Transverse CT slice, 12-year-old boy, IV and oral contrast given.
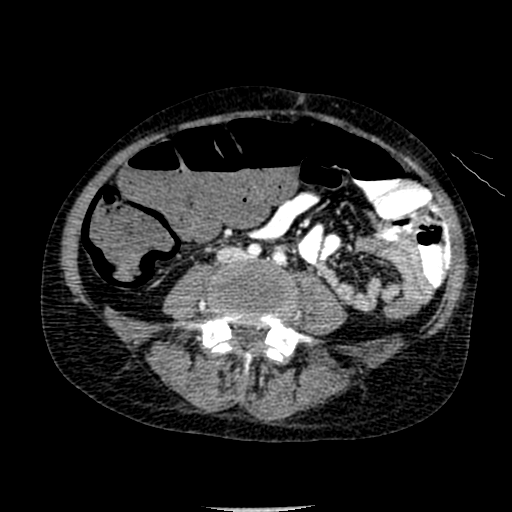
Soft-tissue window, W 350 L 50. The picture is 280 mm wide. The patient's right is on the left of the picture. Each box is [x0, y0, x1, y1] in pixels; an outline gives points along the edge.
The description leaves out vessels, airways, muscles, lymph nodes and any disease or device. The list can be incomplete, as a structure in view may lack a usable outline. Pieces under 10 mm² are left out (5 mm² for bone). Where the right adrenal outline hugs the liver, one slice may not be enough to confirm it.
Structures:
Large intestine: outline 238,118 277,120 303,127 304,144 298,164 296,191 275,203 266,218 255,227 237,228 224,224 216,238 210,241 182,241 173,256 156,268 145,285 128,288 106,283 90,263 80,239 86,209 102,186 128,157 150,142 186,128; outline 403,300 414,301 418,303 420,307 415,313 405,319 393,319 384,312 383,309 385,306
Small intestine: outline 300,192 309,192 315,194 318,197 318,201 305,210 282,236 274,240 261,240 252,238 248,235 253,229 260,228 280,205; outline 318,121 339,126 376,143 420,176 435,196 447,223 450,256 445,274 430,297 421,300 401,297 382,301 369,311 357,310 344,303 300,256 300,242 321,221 325,232 335,233 340,238 328,256 329,263 352,288 359,291 367,274 393,275 396,272 386,258 365,253 353,245 356,237 382,225 380,214 355,182 332,189 300,188 299,173 308,148 310,130
Skeleton: outline 227,317 232,318 229,320 227,319 225,321 229,327 231,337 226,340 225,339 224,341 230,347 230,349 224,352 213,351 211,347 206,347 203,343 202,326 209,321 224,319; outline 268,316 270,318 277,319 284,327 292,330 299,335 307,337 309,340 298,340 294,348 288,355 281,355 282,359 280,361 271,358 267,354 267,351 269,348 273,347 265,342 266,336 271,329 271,326 263,320 264,317
Outer skin contour: outline 241,85 276,86 329,94 381,112 409,130 434,154 461,197 475,233 479,258 467,358 450,397 433,414 415,425 368,439 292,443 240,441 170,431 139,423 104,407 68,381 54,363 42,328 42,264 50,229 69,192 112,144 147,117 192,96